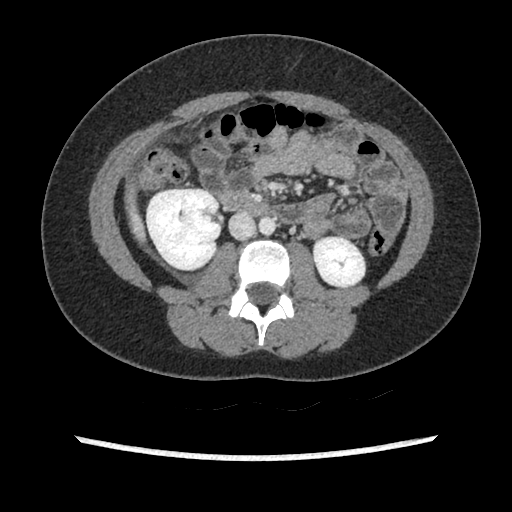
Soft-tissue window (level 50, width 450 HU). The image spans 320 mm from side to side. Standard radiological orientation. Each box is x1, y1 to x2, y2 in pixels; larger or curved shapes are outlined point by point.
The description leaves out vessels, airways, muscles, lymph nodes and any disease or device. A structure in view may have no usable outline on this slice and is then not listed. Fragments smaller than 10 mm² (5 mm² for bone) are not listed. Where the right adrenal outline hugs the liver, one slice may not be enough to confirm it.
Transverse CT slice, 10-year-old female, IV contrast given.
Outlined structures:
Liver at outline [132, 174, 137, 179, 136, 202, 139, 213, 145, 225, 145, 243, 140, 243, 134, 237, 125, 212, 125, 187, 129, 176]. Large intestine at x1=137 y1=146 x2=190 y2=189; outline [278, 102, 285, 102, 297, 108, 321, 114, 329, 119, 329, 124, 323, 128, 303, 126, 296, 129, 286, 129, 277, 125, 264, 137, 244, 138, 236, 141, 221, 138, 214, 129, 215, 119, 225, 111, 234, 111, 257, 103, 272, 104]; x1=368 y1=226 x2=394 y2=257. Right kidney at outline [195, 187, 208, 191, 218, 201, 215, 215, 221, 227, 210, 259, 200, 268, 186, 271, 171, 266, 161, 257, 148, 231, 146, 211, 151, 198, 160, 190]. Small intestine at outline [336, 121, 348, 122, 361, 130, 397, 166, 407, 187, 407, 201, 403, 223, 396, 236, 386, 234, 374, 225, 364, 236, 356, 239, 331, 232, 311, 238, 299, 223, 286, 224, 272, 214, 271, 209, 276, 205, 300, 202, 328, 192, 337, 193, 329, 217, 354, 210, 368, 198, 355, 177, 346, 180, 316, 170, 298, 176, 275, 173, 246, 191, 230, 190, 215, 195, 201, 184, 188, 155, 188, 149, 210, 127, 219, 139, 233, 143, 263, 139, 278, 127, 287, 131, 320, 131]. The duodenum is at outline [227, 192, 246, 192, 253, 199, 257, 201, 266, 202, 269, 209, 265, 213, 257, 217, 253, 216, 247, 210, 241, 207, 232, 211, 222, 204, 218, 199, 218, 196]. Left kidney: x1=313 y1=236 x2=365 y2=287. The bones are at outline [261, 240, 275, 242, 285, 249, 289, 263, 289, 274, 280, 286, 267, 280, 249, 283, 244, 289, 248, 301, 257, 308, 259, 315, 264, 317, 279, 303, 280, 297, 284, 294, 291, 301, 293, 315, 270, 322, 265, 331, 263, 343, 260, 345, 256, 324, 238, 314, 232, 317, 229, 312, 232, 297, 240, 287, 241, 278, 238, 267, 242, 252, 247, 245]. Skin surface at outline [242, 34, 285, 34, 310, 38, 342, 48, 373, 64, 431, 114, 467, 170, 477, 200, 481, 227, 471, 282, 458, 309, 443, 328, 424, 345, 393, 363, 367, 373, 325, 381, 269, 377, 217, 380, 171, 377, 124, 363, 97, 348, 70, 323, 54, 298, 42, 254, 42, 210, 52, 170, 74, 129, 106, 93, 145, 64, 190, 44].